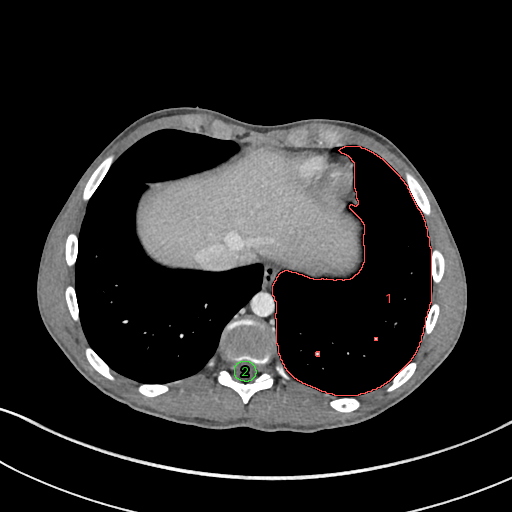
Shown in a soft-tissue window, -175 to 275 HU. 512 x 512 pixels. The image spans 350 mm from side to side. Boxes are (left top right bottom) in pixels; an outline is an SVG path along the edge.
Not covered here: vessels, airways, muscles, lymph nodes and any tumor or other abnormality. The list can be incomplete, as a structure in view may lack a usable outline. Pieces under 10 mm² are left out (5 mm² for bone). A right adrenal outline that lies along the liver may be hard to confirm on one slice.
CT, axial slice, male aged 16, contrast given.
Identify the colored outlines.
1: left lung
2: spinal canal
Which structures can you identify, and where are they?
Spinal canal: (234 361 256 381)
Right lung: outline M159 130H180L228 140L236 144L237 150L212 167L172 179L144 183L146 187L137 200L134 214L135 237L143 253L154 264L168 270L226 272L259 264L263 274L259 289L224 325L213 354L198 371L164 383H143L113 369L88 342L76 296V260L88 203L110 167L139 140Z
Left lung: outline M344 146H360L373 152L400 176L423 216L431 248V302L419 346L411 360L389 381L358 395L326 393L302 383L286 370L276 343V302L272 295V285L284 270L314 279L343 280L351 278L362 266L364 225L349 208L350 204L355 206L358 201L354 188V163L338 150Z
Heart: outline M300 150L334 152L346 156L350 160L352 165L351 196L342 209H336L324 204L296 179L291 170L290 159L294 152Z
Esophagus: (262 264 279 290)
Liver: outline M259 148L281 154L292 177L303 190L325 208L355 221L358 259L349 272L337 274L294 267L255 251L243 253L232 267L211 270L163 262L148 251L140 235L138 215L142 202L151 192L225 168Z
Skeleton: (65 234 77 265); (65 287 78 319); outline M108 158H111V161L105 174L90 196L85 199L83 194L86 184L97 168Z; outline M87 349L92 350L108 367V371L112 379L102 375L92 366L88 361L86 355Z; (139 384 167 397); outline M222 371L227 372L234 381L244 385L252 384L260 376L263 374H267L272 380V384L270 387L254 392L247 402L244 403L241 396L234 389L226 385H223L219 382L218 377L220 375V372Z; (229 321 252 327); outline M244 356L256 360H263L265 358L267 359L263 363H257L245 357L238 359Z; (278 368 286 377); (330 398 359 412); outline M412 363L415 364V369L411 376L401 385L389 391L388 389L393 384L395 377L409 364Z; outline M408 175L412 177L423 190L430 206L429 213H425L416 202L408 184Z; (426 304 439 333); (432 251 444 282)
Outer skin contour: outline M186 107L212 110L263 127L312 119L358 124L386 138L415 168L433 195L457 247L465 275L467 303L463 325L454 346L409 394L369 419L336 429L311 433L265 431L250 427L210 429L168 421L117 401L91 383L65 355L46 328L37 297L40 260L52 225L81 177L117 136L144 116L169 108Z